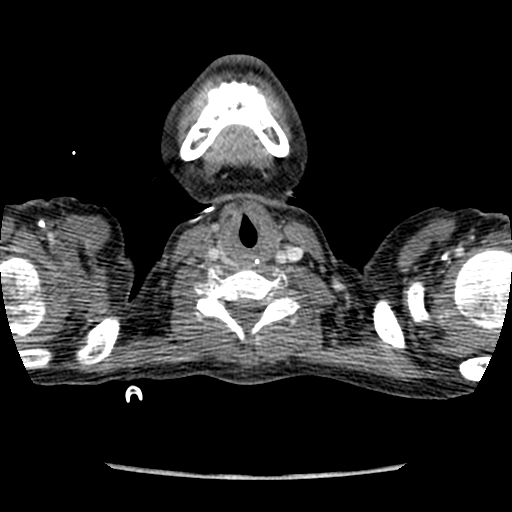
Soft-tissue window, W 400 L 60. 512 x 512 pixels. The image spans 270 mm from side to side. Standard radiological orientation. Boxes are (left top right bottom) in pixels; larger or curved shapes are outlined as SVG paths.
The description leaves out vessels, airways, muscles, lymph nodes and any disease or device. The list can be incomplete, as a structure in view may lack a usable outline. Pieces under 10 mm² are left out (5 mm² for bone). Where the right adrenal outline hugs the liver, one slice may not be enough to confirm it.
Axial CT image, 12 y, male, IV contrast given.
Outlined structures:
Spinal canal: (234 299 257 319)
Esophagus: (242 252 262 268)
Bones: outline M12 258H21L32 265L43 294V319L35 328L24 335L13 332L4 302L1 264Z; (21 349 48 367); outline M107 318L115 320L118 323V331L112 348L106 356L98 361L92 363L83 362V359H79V351L87 345L89 333L98 324Z; outline M233 81L254 86L264 97L269 112L288 141V152L280 157L273 155L248 126L230 124L220 130L200 156L191 160L183 159L180 155L182 144L208 103L207 93L222 83L229 84Z; outline M243 270H251L271 282L279 279L278 286H273L260 299L241 297L239 294L236 299H226L223 296L217 298L229 316L241 328L243 333V338L241 339L223 320L215 316L203 314L196 306L198 300L207 297L205 293L201 292H205L206 289L210 287V284L215 283L219 286L221 284L220 280H224Z; outline M282 298L291 299L298 305V307L293 313L288 314L278 320L265 324L253 333L252 329L260 320L268 305L273 301Z; (374 301 403 347); (407 283 427 321); outline M487 250L507 252L510 254L511 260L503 318L500 326L491 328L479 325L471 317L460 313L454 297L455 281L463 265L476 254Z; (460 357 488 380)
Skin surface: outline M231 54H245L264 62L289 94L307 142V162L296 199L317 222L332 249L344 260L353 264L365 261L396 225L427 209H476L510 219V302L487 365L467 393L442 400L412 399L315 376L258 384L189 376L133 383L46 385L29 373L1 302V214L15 204L43 198H73L100 206L118 222L135 267L140 271L147 269L172 232L194 210L191 198L170 174L162 159L160 140L165 118L175 100L210 63Z